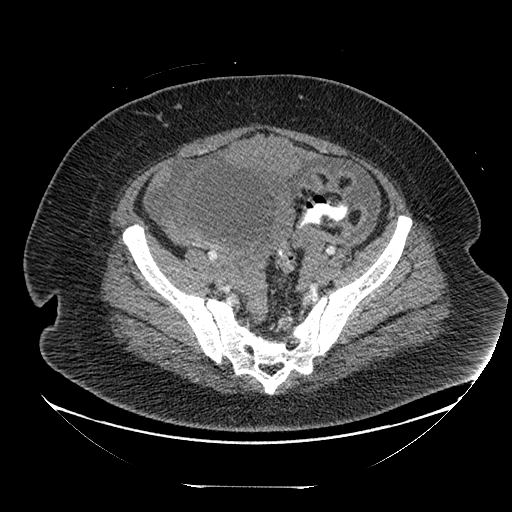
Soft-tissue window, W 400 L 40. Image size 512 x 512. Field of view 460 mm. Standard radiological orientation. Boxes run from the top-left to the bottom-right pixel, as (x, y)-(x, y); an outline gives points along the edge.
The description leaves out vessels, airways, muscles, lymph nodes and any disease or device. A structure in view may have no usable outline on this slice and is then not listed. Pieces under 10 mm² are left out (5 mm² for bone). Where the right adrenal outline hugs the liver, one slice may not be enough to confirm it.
Pediatric CT, axial slice, female aged 15, contrast-enhanced.
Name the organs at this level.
Urinary bladder and large intestine.
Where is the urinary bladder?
Outline (217, 154) (225, 156) (237, 168) (265, 174) (276, 187) (279, 210) (274, 230) (267, 245) (259, 251) (234, 252) (209, 245) (184, 232) (175, 219) (173, 204) (177, 189) (188, 175).
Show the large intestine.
Outline (314, 192) (323, 192) (342, 200) (349, 208) (349, 212) (345, 218) (338, 222) (325, 219) (319, 226) (306, 224) (296, 235) (293, 242) (297, 256) (296, 267) (290, 275) (279, 272) (274, 268) (272, 258) (292, 231) (304, 200) (308, 195).
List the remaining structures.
Skeleton: outline (399, 216) (409, 218) (412, 223) (402, 253) (388, 277) (358, 303) (330, 347) (311, 359) (312, 370) (305, 374) (293, 368) (273, 393) (265, 391) (263, 384) (253, 375) (237, 374) (225, 354) (219, 363) (204, 352) (183, 314) (142, 274) (123, 238) (127, 228) (141, 227) (157, 267) (178, 290) (202, 298) (205, 307) (209, 299) (224, 303) (229, 299) (239, 326) (264, 341) (283, 344) (290, 352) (300, 344) (300, 339) (294, 334) (295, 329) (320, 299) (325, 297) (327, 300) (331, 293) (359, 278) (376, 261) (390, 241) with a hole (246, 343) (255, 351) (253, 356) (243, 347) with a hole (277, 361) (282, 361) (285, 366) (273, 376) (258, 368) (261, 362)
Outer skin contour: outline (257, 74) (317, 76) (358, 88) (411, 118) (430, 135) (452, 163) (469, 190) (480, 217) (480, 233) (471, 249) (472, 256) (501, 285) (507, 297) (492, 354) (471, 384) (425, 397) (352, 427) (286, 437) (233, 437) (296, 434) (224, 433) (229, 436) (225, 436) (169, 427) (101, 401) (45, 361) (39, 347) (40, 336) (54, 319) (57, 309) (51, 302) (37, 304) (32, 300) (23, 273) (23, 254) (40, 201) (67, 151) (96, 121) (127, 102) (193, 80)